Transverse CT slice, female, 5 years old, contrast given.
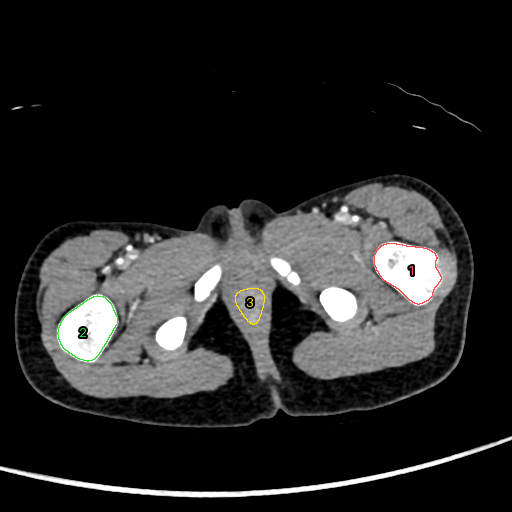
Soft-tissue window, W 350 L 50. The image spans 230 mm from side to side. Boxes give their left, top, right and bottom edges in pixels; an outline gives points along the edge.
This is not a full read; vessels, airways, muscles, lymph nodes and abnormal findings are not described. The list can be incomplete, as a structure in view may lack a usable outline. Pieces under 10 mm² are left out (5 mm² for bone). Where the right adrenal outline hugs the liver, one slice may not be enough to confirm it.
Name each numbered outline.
1: left proximal femur
2: right proximal femur
3: rectum
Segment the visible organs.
The right proximal femur is at outline (97, 295) (105, 297) (111, 303) (117, 316) (117, 324) (99, 354) (94, 359) (87, 361) (79, 359) (65, 350) (60, 344) (57, 332) (61, 320) (68, 312) (87, 299); about 5.5 cm² on this slice. Rectum at outline (247, 288) (258, 288) (262, 291) (265, 297) (259, 319) (254, 324) (247, 321) (235, 302) (236, 293) (240, 290); about 1.6 cm² on this slice. Left proximal femur at outline (386, 243) (423, 247) (435, 253) (437, 257) (435, 266) (441, 279) (428, 300) (419, 304) (414, 303) (397, 288) (381, 278) (374, 265) (374, 254) (381, 245); about 5.9 cm² on this slice. The other bones are at outline (174, 317) (184, 318) (186, 321) (186, 328) (182, 342) (174, 349) (166, 349) (157, 342) (156, 333) (163, 324); outline (214, 266) (218, 266) (220, 269) (219, 279) (210, 290) (209, 294) (199, 301) (195, 298) (195, 284) (208, 270); left=271, top=258, right=299, bottom=284; outline (329, 287) (341, 288) (349, 292) (355, 298) (356, 311) (350, 318) (344, 321) (338, 321) (333, 319) (325, 310) (320, 301) (320, 294). Outer skin contour at outline (385, 175) (410, 176) (434, 188) (459, 216) (471, 246) (473, 284) (463, 349) (453, 370) (430, 389) (368, 411) (326, 417) (278, 416) (241, 427) (202, 429) (144, 425) (77, 412) (41, 395) (23, 373) (14, 335) (16, 294) (30, 255) (55, 228) (76, 221) (147, 222) (185, 227) (219, 206) (258, 201) (286, 208) (333, 188).